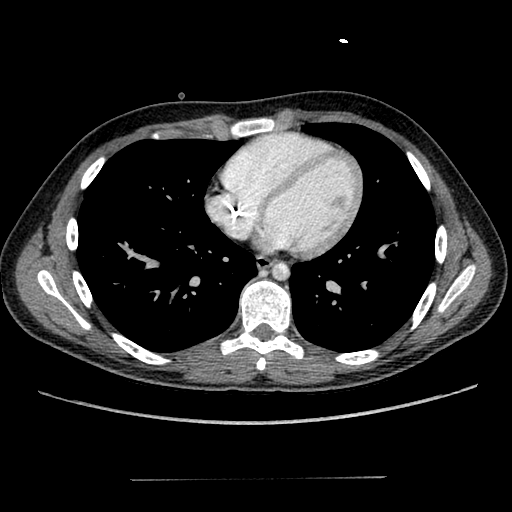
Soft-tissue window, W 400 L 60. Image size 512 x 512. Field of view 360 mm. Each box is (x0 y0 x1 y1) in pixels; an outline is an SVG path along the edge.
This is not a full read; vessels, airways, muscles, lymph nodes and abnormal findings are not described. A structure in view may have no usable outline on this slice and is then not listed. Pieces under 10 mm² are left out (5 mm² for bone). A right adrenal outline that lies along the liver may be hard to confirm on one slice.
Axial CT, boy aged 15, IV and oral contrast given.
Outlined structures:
- Right lung: outline M141 140H236L240 143L209 179L202 202L209 221L254 258L256 273L241 288L235 315L221 332L173 351H154L121 332L98 306L78 262V215L86 190L115 154Z with a hole M124 239L136 251L158 259L162 264L145 270L141 262L133 258L127 260L117 244Z with a hole M188 243L196 247V254L186 246Z with a hole M193 275L201 278L199 286L194 289V296L187 285Z with a hole M179 283L181 287L168 306L169 292Z with a hole M151 289L162 292L154 302L149 292Z
- Heart: outline M276 131H294L332 142L355 158L362 174L361 199L349 227L332 247L308 260L266 255L237 243L215 226L204 208L206 189L218 169L250 139Z
- Spinal canal: (255 323 272 340)
- Esophagus: (256 255 272 269)
- Left lung: outline M327 123L357 124L392 142L407 159L425 190L435 219L433 266L411 314L379 343L355 351H338L308 340L299 331L292 309V267L318 258L333 248L354 223L364 196V175L354 155L336 141L304 129L307 124Z with a hole M396 239L400 241L398 246H391L386 251L388 259L382 260L375 255L382 243Z with a hole M327 279L341 285L340 296L325 288Z with a hole M364 279L368 281L365 291L357 285Z
- Bones: outline M42 270H45L50 274L59 294L77 314L89 324L88 329L82 327L67 306L57 297L47 293L44 290L38 281L37 277L38 273Z; (66 219 77 249); outline M74 272H77L82 277L91 294V301L88 306L85 305L80 299L75 288L73 283Z; outline M100 158L103 159L101 167L92 180L85 187H82L81 181L83 175L87 169Z; outline M115 334L122 336L145 350L168 361L163 363H147L138 359L127 352L116 342L114 339Z; outline M243 333H246L253 338H257L261 342L271 341L277 336L282 335L301 348L303 352L302 356L300 358H297L282 349H273L267 353L262 354L250 347H241L224 354L222 352V343L226 340L236 339Z; (232 119 273 135); (241 281 289 332); (256 357 266 369); (337 350 377 364); outline M409 152L420 163L427 174L429 179L428 189L423 184L412 166L408 157Z; outline M430 284L435 285V293L433 299L419 323L413 328L412 326L414 322V311L424 292Z; (435 226 446 262); outline M469 266L474 267L473 275L469 283L442 311H440L438 308L447 292L455 280Z
- Skin surface: outline M312 90L353 92L396 108L431 136L461 174L491 220L509 265V279L501 301L479 329L418 366L385 381L343 391L296 395L243 391L200 393L135 383L50 347L28 334L14 320L1 296V244L55 166L90 131L131 110L179 98L236 102Z